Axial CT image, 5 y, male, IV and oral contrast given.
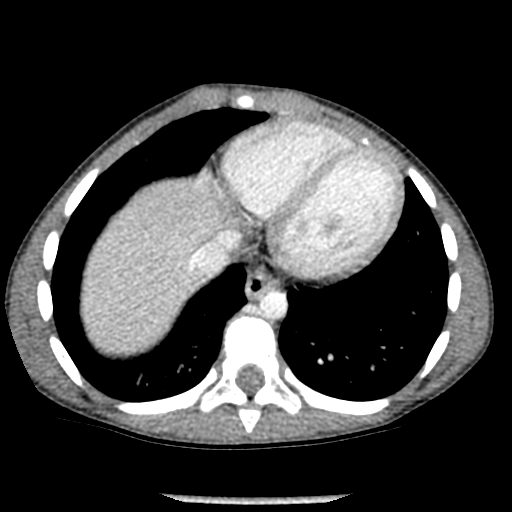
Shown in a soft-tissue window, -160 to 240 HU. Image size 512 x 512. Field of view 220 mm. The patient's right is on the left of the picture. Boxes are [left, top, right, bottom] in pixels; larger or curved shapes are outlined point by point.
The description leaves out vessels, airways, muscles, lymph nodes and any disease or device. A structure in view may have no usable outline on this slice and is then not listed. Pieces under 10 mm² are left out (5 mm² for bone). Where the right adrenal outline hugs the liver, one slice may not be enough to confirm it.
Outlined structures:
[{"structure": "spinal canal", "location": ["[236, 364, 264, 392]"]},
{"structure": "right lung", "location": ["outline 220,108 253,112 255,122 223,141 199,168 182,174 163,175 139,185 107,217 82,263 77,313 88,346 101,358 119,363 137,360 158,348 190,300 233,265 241,266 245,272 245,302 225,321 217,355 197,383 178,393 155,399 129,401 113,397 82,374 60,338 54,318 51,286 60,240 72,214 94,182 120,158 168,124 198,112"]},
{"structure": "left lung", "location": ["outline 407,180 413,183 429,208 446,257 446,308 441,329 418,370 394,392 364,400 328,395 300,380 280,349 278,340 288,314 288,293 292,289 323,289 347,280 367,267 398,227 406,200"]},
{"structure": "heart", "location": ["outline 284,119 326,126 384,154 401,174 403,202 397,223 379,252 354,273 325,281 306,281 283,270 269,254 265,222 235,205 217,179 220,156 234,138 267,122"]},
{"structure": "esophagus", "location": ["[245, 269, 276, 299]"]},
{"structure": "liver", "location": ["outline 201,174 216,187 246,226 241,249 229,265 185,300 166,333 151,348 127,357 97,351 88,339 80,309 84,267 94,243 114,215 143,186 167,178"]},
{"structure": "bones", "location": ["[37, 281, 52, 319]", "[43, 232, 58, 268]", "outline 53,337 60,342 75,366 81,382 80,384 77,384 68,375 58,361 50,344 50,339", "[65, 170, 97, 214]", "outline 212,368 216,372 216,378 200,392 193,404 186,408 180,408 155,414 134,414 120,408 121,405 127,403 140,403 162,400 186,392 199,384 207,376", "outline 242,317 261,319 269,324 275,343 274,357 278,364 278,377 299,398 300,407 295,413 292,414 275,403 261,404 256,401 255,395 265,384 265,377 263,370 255,363 242,365 234,379 235,384 245,394 242,403 222,402 208,411 200,408 203,396 222,377 222,364 227,357 224,343 226,331 232,322", "[238, 96, 253, 106]", "[239, 409, 259, 432]", "outline 287,368 303,385 325,396 351,402 372,402 385,400 387,404 373,413 360,415 334,412 310,405 304,399 302,390 285,378 284,374", "[409, 169, 435, 206]", "[421, 332, 448, 376]", "[442, 224, 457, 259]", "[448, 273, 461, 310]"]},
{"structure": "skin surface", "location": ["outline 215,83 290,88 343,105 394,136 448,192 479,244 493,298 489,342 477,362 453,385 402,417 379,427 328,439 261,445 200,445 139,435 70,411 46,396 36,385 21,357 2,303 4,283 24,236 61,185 119,129 181,92"]}]